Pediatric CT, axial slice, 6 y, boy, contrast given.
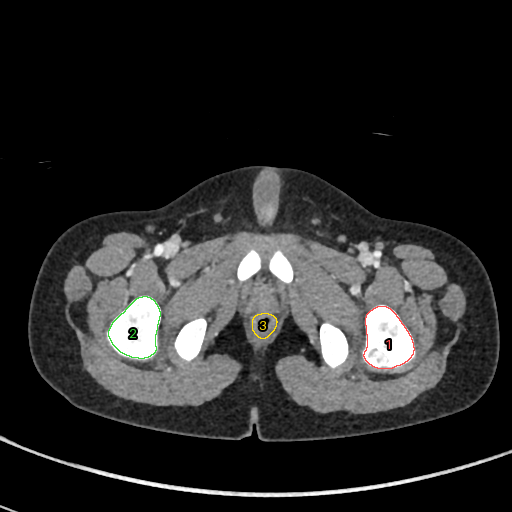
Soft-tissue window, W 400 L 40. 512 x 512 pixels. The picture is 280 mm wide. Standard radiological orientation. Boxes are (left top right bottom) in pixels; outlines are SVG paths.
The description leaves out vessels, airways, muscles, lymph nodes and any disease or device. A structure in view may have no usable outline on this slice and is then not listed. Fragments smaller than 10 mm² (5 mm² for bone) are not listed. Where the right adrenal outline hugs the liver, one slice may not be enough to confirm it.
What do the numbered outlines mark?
1: upper left femur
2: upper right femur
3: rectum
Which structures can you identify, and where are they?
Rectum: (252 313 277 338)
Upper right femur: (108 296 160 358)
Upper left femur: (363 306 414 368)
Remaining bones: (175 318 206 360); (237 250 260 280); (270 251 293 282); (320 323 348 367)
Body surface (skin): outline M248 166L308 172L380 216L437 228L473 251L491 282L499 325L495 372L484 393L474 403L440 419L356 437L295 442L253 438L221 440L174 435L112 421L79 409L47 384L30 352L28 315L38 272L54 242L71 226L92 216L156 208L210 177Z